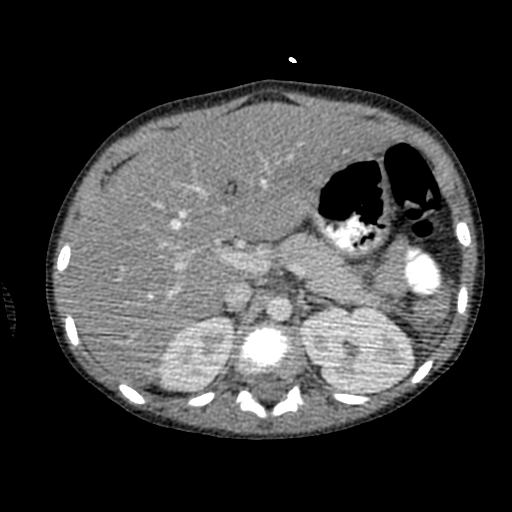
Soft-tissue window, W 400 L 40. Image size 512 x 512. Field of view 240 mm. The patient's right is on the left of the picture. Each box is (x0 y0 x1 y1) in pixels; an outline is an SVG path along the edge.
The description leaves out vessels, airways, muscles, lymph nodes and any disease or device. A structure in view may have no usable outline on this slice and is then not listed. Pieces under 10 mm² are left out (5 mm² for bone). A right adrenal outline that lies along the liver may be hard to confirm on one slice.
Axial CT image, 5 y, male, IV and oral contrast given.
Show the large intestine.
Outline M396 144L413 146L430 163L451 213L453 231L463 256V271L455 303L449 316L430 330L418 325L414 319L412 302L440 288L444 274L434 255L401 224L394 212L384 169V154Z; 15.9 cm².
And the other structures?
Spinal canal: outline M268 371L276 372L281 377L284 383V388L281 395L271 401L258 399L252 391V382L255 377L262 372Z
Liver: outline M263 103L294 104L367 120L399 133L402 138L376 153L348 159L328 172L317 187L304 221L279 238L246 297L232 311L192 321L172 334L163 348L159 374L149 385H135L117 377L104 368L84 344L70 302V260L88 210L104 184L150 146L201 122Z; 103.7 cm²
Stomach: outline M370 157L381 165L391 232L381 249L354 258L337 250L320 233L315 219L316 198L329 176L354 160Z; 13.2 cm²
Pancreas: outline M300 232L309 234L326 244L361 274L368 289L367 297L363 302L346 304L338 301L279 264L275 253L277 245L285 238Z; 8.3 cm²
Small intestine: outline M399 236L412 239L429 255L435 261L440 275V282L436 288L402 301L384 295L370 279V271L375 261L389 243Z; 7.1 cm²
Right kidney: outline M218 316H225L233 323V341L222 368L208 385L199 391L179 392L169 389L161 378V372L164 352L170 340L186 326Z; 8.9 cm²
Left kidney: outline M356 307L375 308L386 316L405 334L413 353V365L407 374L379 391L351 393L334 387L325 380L304 347L302 327L308 319L325 310H351Z; 16.3 cm²
Bones: (57 246 70 270); (65 317 78 344); (119 384 143 403); (189 392 213 405); (237 391 265 416); outline M262 328H273L275 330H278L280 334L286 338L285 343L288 346L283 355L274 365L267 364L264 366H259L249 357L244 358L241 356L243 352L242 346L247 340L246 338L256 329L260 330Z; (273 387 302 415); (335 393 366 404); (412 361 431 382); (456 222 470 245); (458 288 467 312)
Skin surface: outline M259 80H293L357 88L382 94L416 111L437 129L459 160L475 195L483 230L485 269L481 302L471 333L451 366L401 407L365 423L314 436L234 439L172 429L146 421L112 401L75 370L58 343L46 302V254L54 221L74 180L105 139L130 119L155 106Z